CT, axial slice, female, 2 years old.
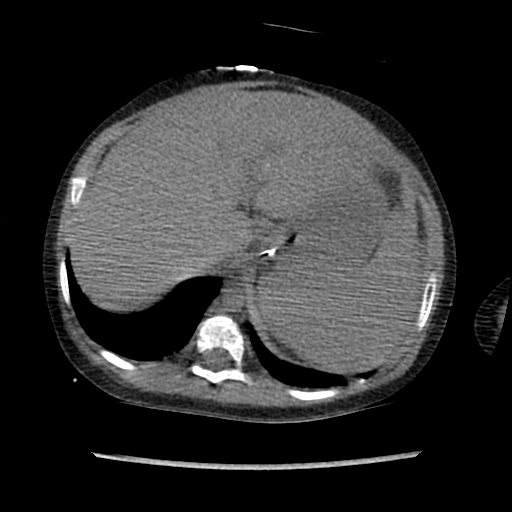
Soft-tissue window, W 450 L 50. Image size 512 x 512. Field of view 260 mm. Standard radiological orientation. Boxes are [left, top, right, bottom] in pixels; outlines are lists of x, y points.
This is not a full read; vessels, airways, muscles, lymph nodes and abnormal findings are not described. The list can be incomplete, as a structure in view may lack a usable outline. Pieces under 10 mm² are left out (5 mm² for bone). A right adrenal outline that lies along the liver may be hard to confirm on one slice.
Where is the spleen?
Outline 396,205 403,209 411,224 421,259 417,302 403,338 385,361 363,371 331,369 303,359 272,333 259,313 256,290 262,275 266,271 350,272 363,266 372,259.
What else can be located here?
Vertebral canal: [203, 348, 229, 370]
Right lung: outline 69,269 88,301 111,314 137,314 148,310 164,301 183,282 193,278 218,278 220,285 219,292 205,308 182,346 157,359 133,359 98,343 85,331 70,297
Left lung: outline 250,327 255,331 263,344 280,359 323,372 338,374 345,382 342,385 326,388 309,388 292,386 277,380 269,374 257,358 249,337
Liver: outline 226,89 305,94 334,104 360,120 390,145 409,169 417,188 417,232 400,199 399,176 379,166 375,179 365,175 351,177 251,237 216,273 181,279 149,307 129,312 98,307 84,294 76,280 71,259 71,231 102,162 118,140 153,111 183,98
Stomach: outline 355,178 378,183 384,190 388,207 386,223 367,261 351,270 277,269 267,264 244,268 230,266 231,259 255,237
Bone: [60, 263, 68, 300]; [72, 178, 84, 202]; [102, 352, 133, 369]; outline 194,366 198,366 203,370 208,370 214,373 224,370 237,370 243,375 244,380 227,377 214,382 204,376 195,373 192,369; outline 217,316 229,318 235,325 236,330 241,336 242,350 239,362 234,358 228,349 222,346 221,343 219,345 214,345 210,348 202,350 198,345 198,341 201,339 200,330 204,323 210,318; [290, 391, 334, 400]; outline 431,273 434,274 434,283 436,285 436,288 431,301 429,313 424,324 421,327 419,325 421,321 420,311 424,300 426,280
Body surface (skin): outline 235,65 264,68 340,88 384,109 413,137 443,197 456,253 455,288 445,328 433,353 416,376 397,393 369,408 311,421 262,423 133,405 110,396 85,378 64,353 54,330 44,288 44,238 58,184 77,149 101,122 154,84 197,70; [475, 288, 509, 344]